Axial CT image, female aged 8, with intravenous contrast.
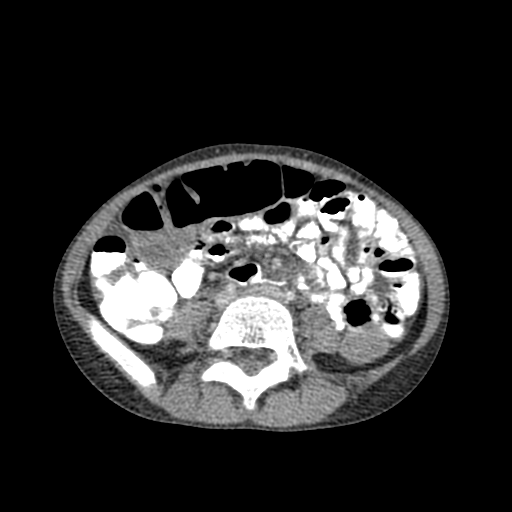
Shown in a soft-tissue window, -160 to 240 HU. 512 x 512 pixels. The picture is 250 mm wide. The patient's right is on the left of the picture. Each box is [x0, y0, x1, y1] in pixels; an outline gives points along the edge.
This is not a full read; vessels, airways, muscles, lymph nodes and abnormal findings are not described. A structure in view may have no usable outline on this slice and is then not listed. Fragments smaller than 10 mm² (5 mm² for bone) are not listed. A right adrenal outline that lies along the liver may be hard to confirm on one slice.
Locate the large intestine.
Outline 252,157 269,157 305,168 315,173 317,178 299,199 275,203 252,215 216,218 207,225 170,277 177,307 157,341 140,343 116,330 97,306 90,280 89,256 92,245 120,208 134,193 160,178 204,164; [338, 325, 394, 363]; 48.1 cm².
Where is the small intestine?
Outline 324,177 341,180 371,195 396,218 415,251 422,281 422,301 411,327 401,339 397,341 378,322 340,329 323,305 308,300 301,292 268,283 240,285 230,281 218,263 206,268 191,299 180,296 173,277 213,222 251,218 280,204 299,202; 52.8 cm².
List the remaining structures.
- Bones: outline 93,321 98,322 107,332 149,368 153,373 154,381 152,383 143,386 133,378 114,358 102,349 93,338 94,337 91,331; outline 249,296 274,300 287,310 291,318 293,341 306,366 300,371 291,365 287,377 264,389 252,408 246,406 244,397 227,382 202,378 208,368 220,362 238,367 247,376 255,376 277,361 278,355 270,347 227,345 215,348 210,345 210,339 227,307 237,299
- Skin surface: outline 221,144 287,146 329,157 389,193 427,231 441,256 447,276 447,324 428,371 397,404 369,419 324,429 279,432 199,428 136,415 101,393 78,368 60,334 53,300 56,272 70,242 101,205 142,177 182,155